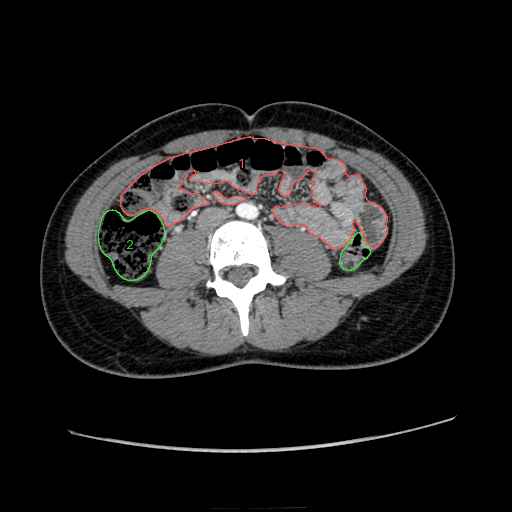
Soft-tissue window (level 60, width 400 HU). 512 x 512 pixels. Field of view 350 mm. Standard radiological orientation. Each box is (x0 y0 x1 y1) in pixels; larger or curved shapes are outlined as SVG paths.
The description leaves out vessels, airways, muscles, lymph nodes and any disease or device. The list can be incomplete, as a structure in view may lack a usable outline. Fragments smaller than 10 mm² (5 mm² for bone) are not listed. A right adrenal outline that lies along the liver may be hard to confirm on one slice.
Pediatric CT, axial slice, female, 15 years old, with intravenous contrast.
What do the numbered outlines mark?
1: small intestine
2: large intestine
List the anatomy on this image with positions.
Large intestine: outline M112 209L119 212L126 220L146 210H151L157 214L163 224L162 242L151 256L148 270L138 279L122 278L114 269L111 260L100 249L98 242L100 221L103 214Z; outline M357 232L361 234L363 243L369 248L370 253L367 258L364 259L354 269L346 270L340 266V254L351 238Z
Small intestine: outline M249 136L317 148L327 158L341 161L349 176L359 175L366 188V198L379 205L387 216V233L380 244L375 248L367 245L355 221L349 240L333 249L302 224L286 226L276 218L272 211L275 206L297 203L320 205L312 198L314 172L311 170L292 184L287 196L278 190L284 177L281 170L262 176L254 194L235 188L227 181H190L195 173L191 170L179 187L199 194L208 203L193 208L184 218L168 226L151 208L133 215L122 210L121 194L156 164L179 154Z; outline M214 191L219 192L226 198L232 196H242L245 199L232 205L225 204L218 201L214 197Z
Bones: outline M231 221H243L260 228L266 241L270 266L276 274L285 278L280 284L268 282L261 291L252 296L248 306L247 335L241 331L238 310L233 302L227 297L219 296L213 287L207 285L208 281L213 282L216 279L213 266L209 261L211 237L217 229Z with a hole M243 263L256 265L259 271L241 289L223 280L217 273L224 266Z
Skin surface: outline M292 100L325 106L367 126L402 152L431 184L447 216L455 258L451 298L435 332L420 347L399 359L353 369L245 364L192 375L148 379L107 373L73 356L55 336L44 312L40 257L52 212L74 179L124 137L180 108L217 103L251 111Z